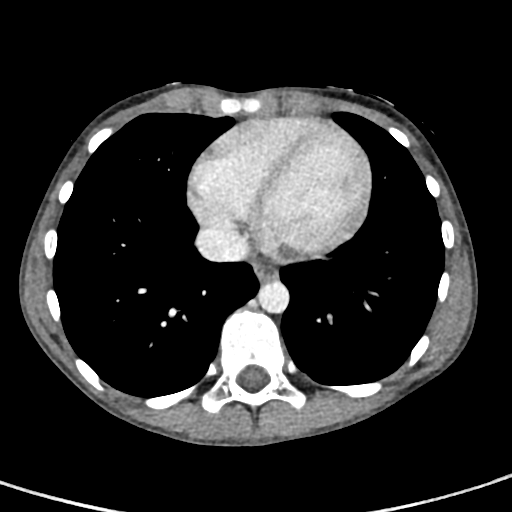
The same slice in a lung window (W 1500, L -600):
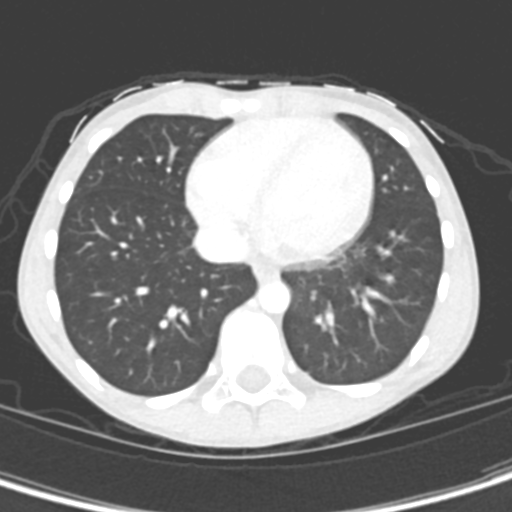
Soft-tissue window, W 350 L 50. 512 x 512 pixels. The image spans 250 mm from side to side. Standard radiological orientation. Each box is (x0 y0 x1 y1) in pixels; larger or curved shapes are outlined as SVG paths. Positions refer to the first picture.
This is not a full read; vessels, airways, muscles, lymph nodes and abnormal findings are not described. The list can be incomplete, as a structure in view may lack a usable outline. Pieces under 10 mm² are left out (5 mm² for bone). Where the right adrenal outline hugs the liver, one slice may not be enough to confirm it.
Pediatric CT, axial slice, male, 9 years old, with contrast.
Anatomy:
- Right lung: outline M144 114H192L232 119V123L199 152L185 178V205L197 225L191 245L208 262L248 264L257 281L255 294L225 316L215 354L205 372L184 389L152 397L128 393L111 385L76 352L64 330L54 286L58 227L78 177L103 143Z with a hole M173 305L182 311L170 320L165 314Z
- Heart: outline M278 117L327 119L357 143L365 155L370 173L365 216L346 241L318 257L287 263H278L263 255L212 261L196 246L201 226L187 201L190 170L202 153L234 126L247 120Z
- Spinal canal: (236 365 269 392)
- Esophagus: (254 264 277 282)
- Left lung: outline M339 112L360 116L378 126L413 159L437 209L443 243V269L429 318L403 361L390 373L372 381L329 385L303 371L286 346L282 317L290 303V290L281 279L280 272L300 265L308 269L314 264L332 260L342 252L341 247L357 234L368 217L373 188L372 165L362 144L335 119Z with a hole M364 297L374 311L372 314L361 305Z with a hole M327 311L334 315L332 326L324 320Z
- Bones: (44 230 56 257); (47 290 59 320); (59 181 72 202); (76 360 102 389); (88 129 111 152); outline M192 387V390L186 396L165 408H153L146 403L148 400L152 398L167 396Z; outline M244 311L263 314L275 326L283 356L281 372L304 396V402L299 408L279 398L268 399L260 404L232 399L216 412H210L202 405L203 397L224 370L221 363L224 326L234 314Z with a hole M248 363L263 366L271 377V381L262 390L253 394L246 392L235 382L236 374Z; (208 365 215 374); (221 100 240 112); (244 100 259 111); (288 362 294 371); (333 383 380 397); (390 128 408 146); (410 336 428 365); (426 176 439 196); (438 273 449 300); (442 221 453 247)
- Skin surface: outline M171 83L202 84L234 91L276 85L344 88L385 100L421 131L441 162L459 202L469 231L477 274V309L473 328L464 348L445 370L389 407L334 431L268 445L214 446L172 439L113 415L88 397L54 364L31 333L19 298L20 265L35 216L66 153L94 118L125 98Z